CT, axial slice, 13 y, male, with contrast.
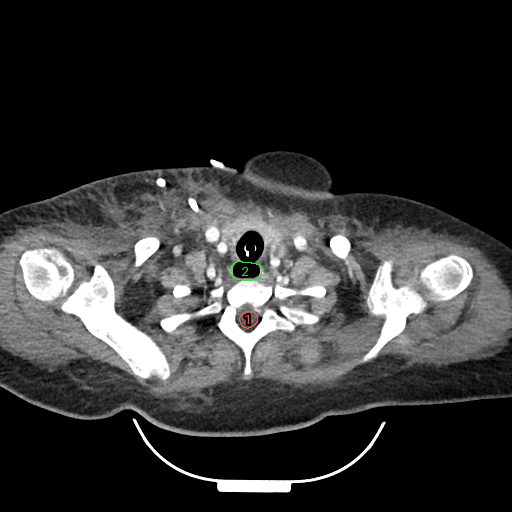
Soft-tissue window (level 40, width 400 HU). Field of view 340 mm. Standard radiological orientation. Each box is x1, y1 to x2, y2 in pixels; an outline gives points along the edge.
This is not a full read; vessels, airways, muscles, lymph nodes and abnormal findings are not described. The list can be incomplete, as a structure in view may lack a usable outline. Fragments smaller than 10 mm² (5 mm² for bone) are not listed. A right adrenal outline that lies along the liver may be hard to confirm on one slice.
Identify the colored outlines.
1: vertebral canal
2: esophagus
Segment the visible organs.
[{"structure": "vertebral canal", "location": ["outline [245, 311, 253, 311, 257, 315, 257, 322, 248, 328, 243, 327, 239, 321, 240, 315]"]},
{"structure": "esophagus", "location": ["outline [236, 261, 259, 264, 262, 269, 260, 276, 252, 280, 235, 279, 232, 277, 230, 271, 232, 265]"]},
{"structure": "bone", "location": ["outline [50, 249, 55, 249, 61, 254, 71, 267, 73, 278, 65, 290, 60, 291, 50, 299, 40, 299, 33, 295, 26, 286, 20, 261, 26, 252]", "outline [97, 266, 105, 270, 113, 285, 114, 311, 157, 347, 167, 364, 169, 372, 166, 377, 155, 371, 145, 377, 138, 375, 109, 344, 95, 336, 79, 316, 63, 309, 63, 304, 80, 285, 92, 278]", "outline [144, 238, 155, 238, 158, 242, 158, 246, 156, 250, 144, 261, 140, 264, 137, 264, 135, 246, 140, 240]", "outline [179, 314, 186, 314, 188, 317, 172, 330, 167, 331, 162, 326, 161, 322, 166, 318]", "x1=174 y1=286 x2=189 y2=297", "x1=201 y1=304 x2=219 y2=313", "x1=213 y1=288 x2=222 y2=295", "outline [243, 281, 252, 281, 269, 287, 272, 292, 260, 305, 255, 306, 247, 301, 236, 308, 235, 322, 246, 333, 256, 328, 267, 310, 287, 321, 289, 318, 284, 314, 282, 308, 297, 310, 316, 317, 316, 320, 312, 323, 293, 322, 290, 329, 277, 327, 263, 335, 251, 349, 248, 360, 248, 372, 246, 371, 247, 359, 243, 349, 227, 336, 219, 326, 222, 316, 230, 304, 228, 300, 229, 291]", "x1=275 y1=286 x2=294 y2=298", "x1=302 y1=286 x2=325 y2=297", "outline [337, 236, 344, 237, 349, 243, 349, 250, 344, 257, 338, 256, 332, 250, 331, 244]", "outline [386, 262, 390, 265, 389, 280, 391, 286, 397, 290, 406, 288, 416, 294, 421, 300, 422, 307, 417, 312, 408, 314, 402, 330, 388, 340, 374, 355, 367, 357, 368, 353, 378, 342, 386, 321, 386, 316, 383, 313, 371, 313, 367, 305, 367, 300, 376, 275]", "outline [449, 256, 456, 256, 464, 260, 471, 269, 471, 278, 461, 291, 447, 299, 444, 299, 428, 284, 422, 276, 422, 273, 429, 265]"]},
{"structure": "body surface (skin)", "location": ["outline [271, 151, 291, 151, 312, 158, 323, 167, 332, 185, 341, 192, 375, 192, 414, 200, 457, 216, 510, 244, 510, 397, 377, 407, 333, 415, 305, 427, 276, 433, 206, 437, 170, 431, 129, 412, 99, 419, 69, 417, 34, 405, 1, 388, 1, 212, 110, 176, 211, 162, 240, 166]"]}]